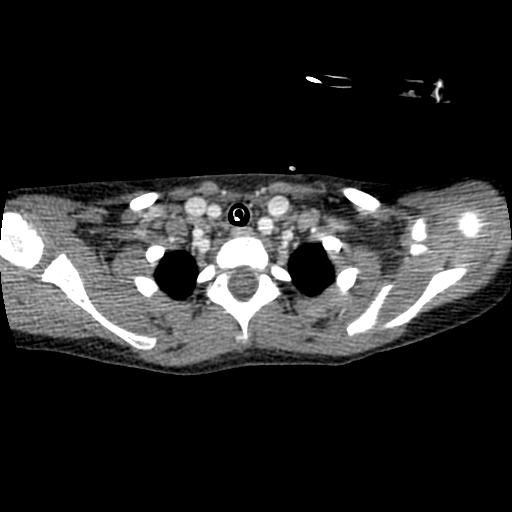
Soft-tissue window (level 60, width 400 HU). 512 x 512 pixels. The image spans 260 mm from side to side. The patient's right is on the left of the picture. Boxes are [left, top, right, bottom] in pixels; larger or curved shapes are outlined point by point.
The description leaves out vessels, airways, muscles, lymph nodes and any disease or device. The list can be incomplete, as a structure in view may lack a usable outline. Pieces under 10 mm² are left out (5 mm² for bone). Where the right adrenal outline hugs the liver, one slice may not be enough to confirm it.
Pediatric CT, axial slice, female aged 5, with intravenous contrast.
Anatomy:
The spinal canal is at outline 239,270 246,270 250,272 254,276 256,281 253,293 246,298 237,297 230,288 230,280 233,274. Right lung at outline 174,252 184,252 193,261 195,266 196,275 193,286 190,291 182,297 173,296 159,284 156,277 156,271 163,259 168,254; 3.6 cm². The left lung is at outline 312,244 316,244 321,247 331,267 333,275 331,280 319,291 316,293 306,293 299,288 292,279 289,264 292,255 298,249; 4.2 cm². Esophagus at [231, 228, 253, 234]. Bones at outline 6,212 20,215 26,222 28,228 35,230 43,243 43,251 38,262 30,268 15,265 1,255 0,246 3,238 2,221; outline 61,253 65,255 78,273 86,295 96,311 109,322 127,332 137,336 154,338 155,343 152,347 144,349 132,345 104,326 81,306 74,303 58,285 53,282 42,280 41,275 45,269; [130, 193, 157, 210]; [135, 277, 156, 296]; [145, 245, 164, 262]; [198, 265, 215, 282]; outline 223,273 228,276 226,284 228,291 236,300 241,302 248,301 254,295 259,285 259,277 262,274 268,276 277,288 277,295 271,301 262,305 248,320 246,331 247,336 245,338 243,337 244,333 240,323 226,311 222,305 212,301 208,295 207,291 212,286 216,278; outline 243,236 253,237 261,242 267,254 266,265 261,270 253,268 246,264 237,265 235,267 220,267 216,261 216,256 222,246 236,237; [271, 266, 289, 280]; [321, 236, 342, 251]; [338, 267, 357, 293]; outline 350,188 356,189 370,195 377,201 378,204 373,210 359,209 359,206 352,202 345,194 345,191; outline 386,285 389,285 391,287 387,291 380,306 377,309 373,323 363,331 356,332 350,335 347,331 348,326 361,317 368,310 379,295 382,288; outline 454,268 462,268 464,270 459,279 453,284 438,292 424,303 416,313 406,322 393,326 388,325 389,322 406,311 420,298 432,278 437,273; [410, 220, 425, 254]; [459, 213, 482, 236]. The skin surface is at outline 252,172 307,172 392,183 433,182 460,176 486,178 499,187 510,207 510,293 484,313 456,327 340,365 255,365 199,375 174,375 64,353 37,351 17,341 1,304 0,282 0,228 4,211 1,207 16,191 34,186 98,180 129,181.